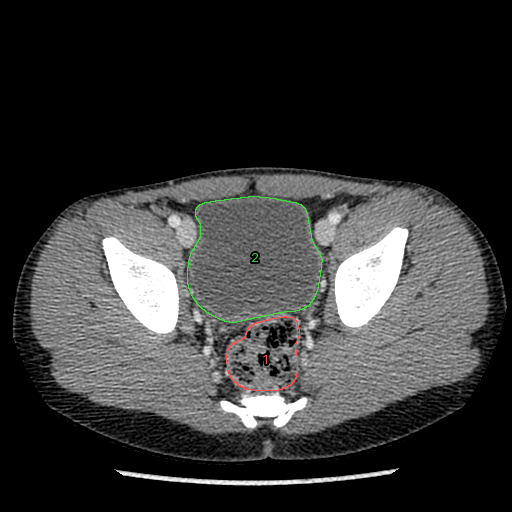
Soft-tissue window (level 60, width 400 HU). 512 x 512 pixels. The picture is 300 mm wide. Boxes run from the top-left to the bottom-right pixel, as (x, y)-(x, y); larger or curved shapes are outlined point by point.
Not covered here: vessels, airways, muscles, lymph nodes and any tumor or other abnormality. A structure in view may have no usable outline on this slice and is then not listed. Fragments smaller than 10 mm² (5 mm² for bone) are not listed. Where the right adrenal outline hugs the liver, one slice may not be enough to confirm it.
Axial CT, boy aged 12, with intravenous and oral contrast.
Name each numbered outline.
1: rectum
2: urinary bladder
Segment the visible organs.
Urinary bladder: outline (248, 196) (296, 202) (305, 208) (311, 238) (322, 259) (321, 270) (317, 291) (308, 306) (229, 322) (202, 309) (188, 288) (188, 260) (200, 236) (195, 209) (204, 202)
Rectum: outline (284, 316) (293, 317) (299, 328) (295, 344) (297, 373) (294, 381) (278, 390) (253, 390) (238, 385) (227, 370) (226, 354) (229, 346) (243, 338) (252, 324)
Bones: outline (106, 238) (118, 240) (130, 251) (162, 264) (172, 273) (178, 293) (177, 320) (172, 330) (157, 333) (146, 327) (129, 310) (117, 292) (110, 274) (103, 247); outline (274, 394) (278, 395) (287, 404) (293, 403) (302, 398) (305, 399) (306, 403) (302, 408) (296, 410) (282, 425) (276, 425) (274, 423) (275, 419) (273, 416) (257, 415) (254, 418) (256, 423) (253, 427) (246, 426) (237, 414) (230, 411) (225, 411) (221, 406) (221, 403) (225, 401) (241, 407) (243, 405) (242, 400) (246, 396) (269, 396); outline (395, 228) (407, 231) (397, 281) (379, 310) (363, 325) (351, 327) (342, 321) (338, 313) (334, 292) (336, 272) (349, 257) (377, 243); (497, 256)-(510, 257)
Skin surface: outline (263, 166) (304, 168) (428, 186) (449, 198) (476, 224) (495, 256) (511, 256) (496, 259) (506, 298) (503, 319) (485, 368) (463, 404) (434, 426) (375, 451) (315, 463) (262, 462) (250, 465) (202, 465) (149, 455) (98, 437) (60, 416) (34, 383) (16, 344) (12, 325) (14, 298) (22, 267) (48, 226) (74, 202) (99, 192) (213, 170)